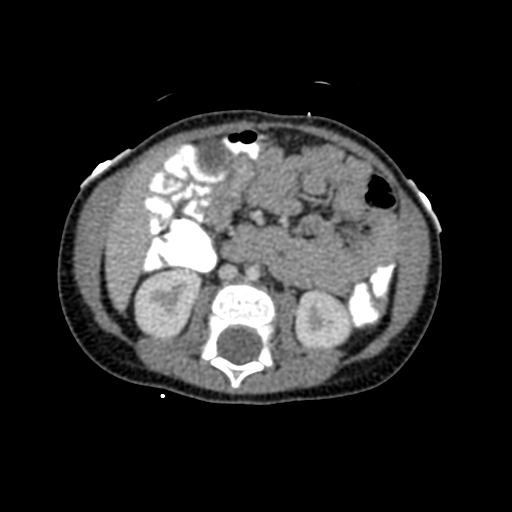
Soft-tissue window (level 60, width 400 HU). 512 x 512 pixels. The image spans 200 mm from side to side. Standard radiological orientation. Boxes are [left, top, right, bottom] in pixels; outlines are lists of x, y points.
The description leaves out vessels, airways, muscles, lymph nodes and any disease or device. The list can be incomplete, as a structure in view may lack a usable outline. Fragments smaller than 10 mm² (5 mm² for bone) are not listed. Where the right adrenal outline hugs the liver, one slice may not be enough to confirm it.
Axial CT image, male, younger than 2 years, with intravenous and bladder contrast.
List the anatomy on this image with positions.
Liver at outline 162,150 168,152 147,178 141,195 141,210 146,223 141,263 127,303 122,311 118,311 110,297 105,276 105,247 110,216 118,195 135,166 144,158. Right kidney at outline 184,268 196,273 201,282 183,329 169,339 160,339 146,334 136,323 134,313 138,288 155,273. The large bowel is at outline 174,216 188,217 198,223 211,238 218,256 217,264 213,270 200,273 189,267 173,266 141,273 146,240 163,231; [222, 127, 263, 160]; [347, 262, 396, 332]. Small bowel at outline 267,133 272,135 277,146 285,150 287,157 298,154 303,143 330,142 372,164 395,187 398,199 396,258 376,264 365,279 357,279 352,284 344,299 324,289 288,287 278,282 259,263 234,263 221,258 218,253 220,244 233,235 242,218 257,227 276,224 288,230 310,214 317,213 325,221 331,220 332,198 329,195 310,195 300,191 296,195 303,203 303,211 293,216 244,203 233,212 230,224 222,232 215,232 182,213 173,215 162,230 147,234 142,208 144,190 150,176 176,146 192,143 197,167 206,175 215,175 222,172 232,158 244,155 256,162. Gallbladder at [195, 137, 229, 174]. Left kidney: outline 320,290 337,298 345,306 351,319 352,329 348,338 340,345 318,350 306,347 299,342 295,333 295,317 301,296 305,292. Bone: outline 244,284 264,292 271,300 274,312 268,323 271,331 264,343 254,327 243,324 228,325 219,333 215,341 216,356 236,366 242,366 258,361 265,345 271,364 265,365 259,371 249,373 237,387 233,387 227,374 213,365 210,360 204,359 202,354 210,338 210,318 215,314 212,304 216,296 226,286. Body surface (skin): outline 224,110 313,115 347,125 382,149 430,204 438,224 441,250 436,304 414,351 383,382 358,393 331,398 269,404 212,402 117,377 95,363 75,339 59,295 59,248 69,210 83,182 103,162 156,131 186,117.